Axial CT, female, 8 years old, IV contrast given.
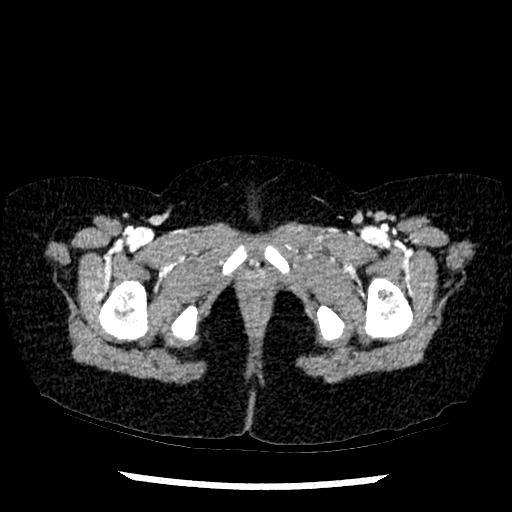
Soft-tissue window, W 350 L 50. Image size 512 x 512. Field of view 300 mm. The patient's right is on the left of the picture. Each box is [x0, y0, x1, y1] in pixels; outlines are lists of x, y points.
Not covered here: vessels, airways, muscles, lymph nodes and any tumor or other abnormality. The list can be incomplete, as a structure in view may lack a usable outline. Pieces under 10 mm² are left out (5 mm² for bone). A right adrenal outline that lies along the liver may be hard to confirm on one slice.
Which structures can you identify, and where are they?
- Right proximal femur: [99, 281, 147, 339]
- Left proximal femur: [365, 278, 412, 337]
- Other bones: [171, 306, 197, 339]; outline 240,246 243,246 244,251 246,253 244,260 228,274 225,274 222,270 224,263; outline 268,246 274,248 287,262 289,269 286,272 282,272 266,258 265,251; [317, 306, 344, 340]
- Outer skin contour: outline 239,154 275,156 313,164 360,190 393,180 439,173 476,174 493,180 499,186 510,213 510,298 487,363 463,400 434,418 406,429 375,433 331,445 285,447 249,437 204,440 140,433 70,411 41,392 22,358 1,297 1,213 12,193 26,184 62,176 102,178 157,190 197,164